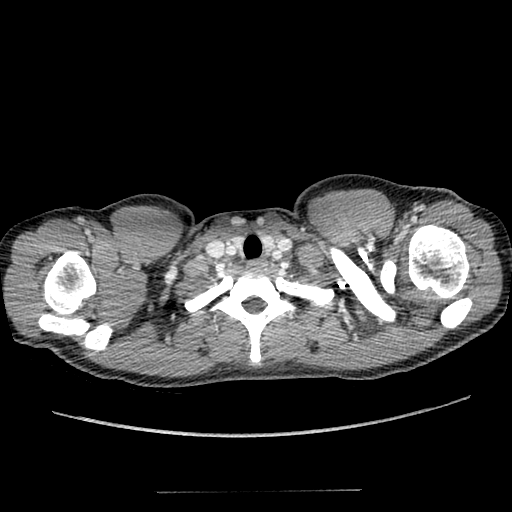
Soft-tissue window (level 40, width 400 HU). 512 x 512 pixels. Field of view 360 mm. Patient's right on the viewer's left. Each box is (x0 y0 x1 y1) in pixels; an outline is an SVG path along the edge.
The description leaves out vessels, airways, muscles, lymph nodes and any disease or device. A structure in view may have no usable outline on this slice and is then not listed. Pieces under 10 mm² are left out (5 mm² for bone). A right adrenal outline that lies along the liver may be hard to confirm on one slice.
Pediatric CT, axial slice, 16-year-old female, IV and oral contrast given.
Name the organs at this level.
Vertebral canal and esophagus.
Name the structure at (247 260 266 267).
Esophagus.
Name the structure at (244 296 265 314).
Vertebral canal.
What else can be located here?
Bone: (39 314 89 335); (44 251 96 314); (85 325 110 350); outline M247 273H257L266 278L279 294L280 299L292 306L283 315L276 316L264 326L259 338L260 359L258 362H253L249 356L251 344L247 328L238 319L220 309H212L230 295L229 289L193 312L185 306L187 301L207 291L209 287L219 284L222 281L220 277L222 274L229 276L234 284Z with a hole M253 295L261 297L268 304L259 314H250L241 305L245 299Z; outline M278 278H281L286 282H297L304 285H311L321 289L331 290L333 293V297L323 305L316 304L312 299L300 295L289 294L283 290H279L276 287V281Z; outline M335 249L343 253L367 275L381 299L393 311L394 316L392 320H381L379 316L374 314L366 307L367 303L365 301L356 296L336 267L332 257V251Z; (380 260 396 292); outline M427 225L448 230L456 234L464 243L469 266L467 277L462 288L451 297H439L430 287L424 290L419 289L410 278L408 250L411 238L419 228Z; (441 298 472 327)
Body surface (skin): outline M342 174H363L409 186L444 188L493 213L509 232L511 242L510 295L498 321L473 340L438 359L386 377L238 379L175 388L145 387L94 377L45 349L20 342L12 331L1 296L0 240L9 229L28 218L72 206L101 208L139 194L166 196L201 218L236 210L284 208L312 184Z